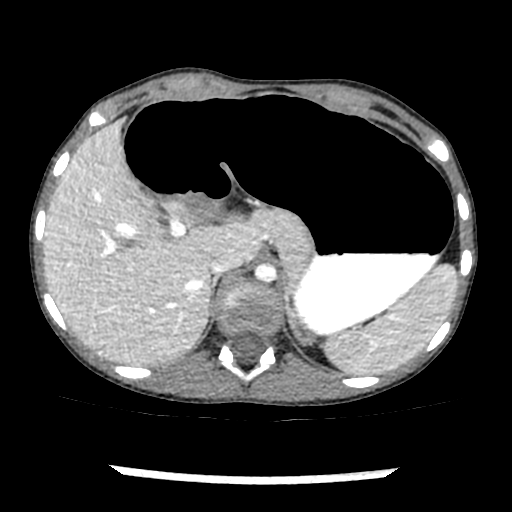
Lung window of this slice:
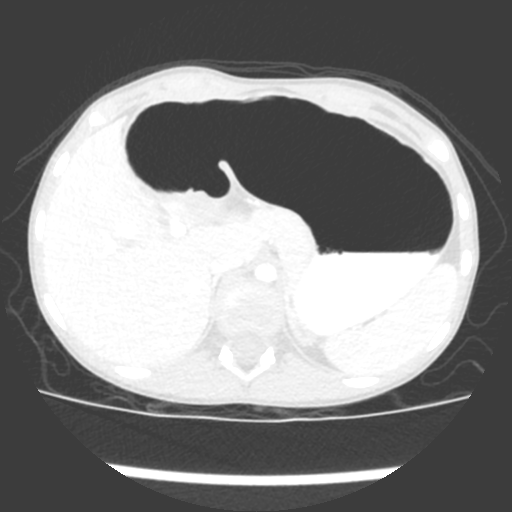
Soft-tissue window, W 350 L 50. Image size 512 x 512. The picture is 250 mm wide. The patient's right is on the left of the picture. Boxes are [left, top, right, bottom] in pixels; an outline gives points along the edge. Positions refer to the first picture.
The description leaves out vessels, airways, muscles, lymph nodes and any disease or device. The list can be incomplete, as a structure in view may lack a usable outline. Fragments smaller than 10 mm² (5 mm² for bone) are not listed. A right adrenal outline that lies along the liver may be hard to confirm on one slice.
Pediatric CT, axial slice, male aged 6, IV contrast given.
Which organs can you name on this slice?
Liver, stomach, duodenum, right adrenal, vertebral canal, pancreas, left adrenal and spleen.
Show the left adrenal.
Outline 284,290 287,292 288,303 293,314 313,337 313,340 309,344 301,345 296,340 290,329 284,306.
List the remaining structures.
Liver: outline 123,116 126,118 119,134 119,154 127,174 138,186 154,196 176,200 187,213 213,224 231,211 239,212 247,216 262,234 259,249 250,260 210,276 207,319 193,345 179,356 157,365 121,363 89,347 62,315 46,276 45,225 54,191 79,147 90,136
Stomach: outline 260,92 304,96 368,118 420,150 442,173 453,193 456,226 436,263 389,307 329,335 313,333 294,309 294,290 312,257 310,237 297,217 255,200 236,183 232,193 220,200 208,200 198,195 157,195 132,177 122,156 122,135 128,120 150,101
Duodenum: [179, 197, 226, 220]
Right adrenal: [209, 276, 217, 314]
Vertebral canal: [231, 329, 264, 361]
Pancreas: outline 257,209 271,209 285,212 298,220 307,234 310,245 310,256 291,291 284,277 274,240 252,218 252,213
Spleen: outline 440,264 450,264 455,269 453,299 442,322 414,355 393,369 377,374 348,373 327,357 324,351 327,339 334,334 360,328 383,315
Bone: [35, 211, 45, 239]; [44, 294, 65, 328]; [53, 152, 69, 175]; [89, 112, 105, 125]; [116, 366, 149, 378]; outline 224,346 226,346 232,354 233,360 231,362 231,365 238,369 244,376 247,376 261,365 260,358 270,347 273,351 274,361 273,363 269,364 267,368 249,379 246,379 244,376 240,376 233,372 222,363 219,356; [343, 377, 378, 388]; [427, 322, 449, 350]; [428, 140, 448, 161]; [457, 194, 468, 219]; [461, 250, 472, 274]
Body surface (skin): outline 175,68 203,68 253,80 332,78 361,82 399,99 443,134 455,153 471,195 477,260 461,319 447,344 422,370 381,393 338,405 194,404 158,399 121,387 90,370 62,343 42,312 30,266 30,219 44,172 67,134 96,101 132,82